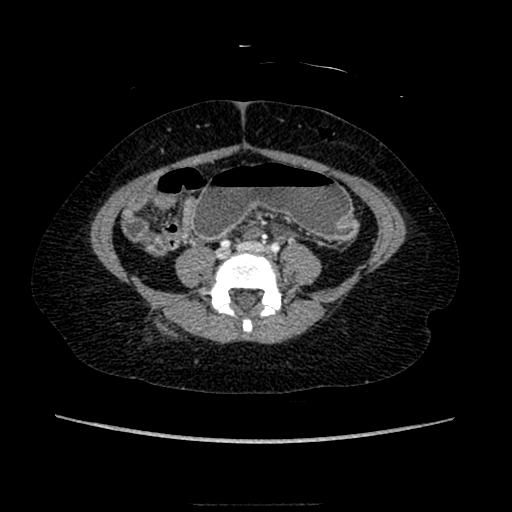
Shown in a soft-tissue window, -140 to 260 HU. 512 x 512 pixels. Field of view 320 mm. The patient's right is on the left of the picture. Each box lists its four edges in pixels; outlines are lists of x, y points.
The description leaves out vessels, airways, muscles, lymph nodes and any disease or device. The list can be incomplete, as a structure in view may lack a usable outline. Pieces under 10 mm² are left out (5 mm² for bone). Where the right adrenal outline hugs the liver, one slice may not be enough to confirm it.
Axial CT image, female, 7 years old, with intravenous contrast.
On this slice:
| Label | Position |
|---|---|
| Small intestine | outline (184, 166) (197, 168) (205, 177) (189, 217) (193, 241) (184, 243) (163, 255) (155, 256) (146, 250) (152, 242) (152, 234) (155, 230) (163, 228) (174, 216) (181, 214) (182, 200) (180, 199) (170, 209) (162, 209) (148, 202) (133, 216) (122, 218) (120, 215) (132, 197) (147, 184) (169, 170); left=243, top=227, right=261, bottom=239 |
| Large intestine | outline (135, 217) (142, 219) (149, 229) (151, 240) (145, 246) (131, 242) (123, 232) (120, 225) (122, 221); outline (269, 161) (316, 170) (337, 180) (346, 190) (358, 222) (353, 240) (337, 242) (325, 239) (305, 230) (286, 214) (259, 204) (223, 236) (213, 240) (198, 237) (191, 226) (192, 213) (209, 181) (232, 166) |
| Bones | outline (252, 255) (262, 257) (269, 263) (275, 277) (277, 291) (280, 295) (279, 308) (272, 314) (262, 315) (264, 291) (261, 288) (231, 287) (228, 290) (230, 298) (228, 305) (233, 314) (218, 311) (212, 305) (211, 292) (216, 283) (216, 275) (220, 267) (240, 256); left=243, top=319, right=251, bottom=331 |
| Skin surface | outline (207, 100) (270, 100) (329, 112) (381, 141) (428, 192) (453, 234) (459, 275) (450, 301) (431, 317) (427, 346) (411, 366) (383, 381) (358, 387) (248, 395) (180, 391) (92, 369) (73, 353) (41, 312) (32, 294) (32, 265) (40, 240) (65, 199) (86, 174) (132, 131) (166, 112) |